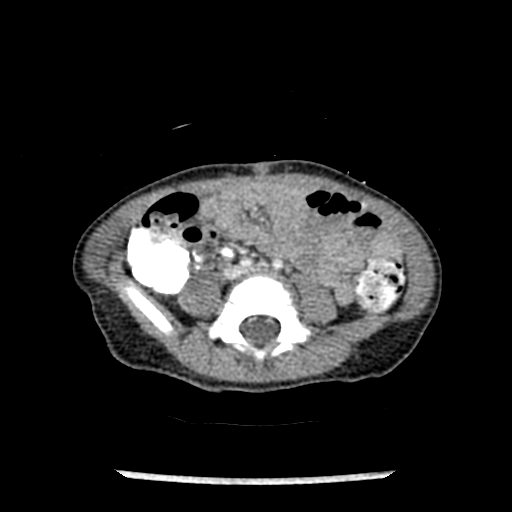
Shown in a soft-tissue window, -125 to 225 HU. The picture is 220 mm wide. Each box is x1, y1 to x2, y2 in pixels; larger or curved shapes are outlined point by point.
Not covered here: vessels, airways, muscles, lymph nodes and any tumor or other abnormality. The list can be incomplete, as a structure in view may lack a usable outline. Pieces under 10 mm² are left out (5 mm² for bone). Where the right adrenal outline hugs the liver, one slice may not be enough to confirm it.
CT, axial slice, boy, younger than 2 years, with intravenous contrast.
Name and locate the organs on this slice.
The large intestine is at outline [174, 189, 195, 192, 202, 205, 190, 221, 169, 234, 176, 244, 188, 251, 190, 257, 189, 275, 180, 290, 173, 294, 161, 293, 133, 277, 127, 259, 127, 246, 129, 231, 136, 217, 156, 198]; x1=354 y1=255 x2=406 y2=314; about 14.2 cm² on this slice. Small intestine: outline [243, 183, 342, 189, 384, 219, 401, 247, 404, 260, 393, 255, 367, 254, 352, 282, 353, 300, 344, 305, 339, 303, 330, 285, 308, 275, 290, 258, 264, 253, 240, 239, 227, 240, 236, 253, 233, 260, 216, 260, 213, 268, 206, 271, 195, 269, 191, 250, 176, 242, 171, 235, 198, 216, 207, 198]; about 27.8 cm² on this slice. The skeleton is at outline [131, 286, 135, 288, 162, 314, 171, 326, 171, 329, 168, 332, 162, 331, 136, 306, 125, 289]; outline [255, 276, 271, 278, 281, 284, 289, 295, 290, 305, 296, 312, 297, 320, 309, 332, 303, 341, 293, 343, 291, 349, 276, 355, 272, 352, 280, 344, 277, 338, 281, 324, 272, 315, 252, 314, 240, 322, 238, 331, 247, 344, 240, 345, 243, 350, 237, 348, 232, 342, 225, 342, 219, 336, 210, 336, 210, 329, 219, 318, 233, 289, 244, 280]; x1=255 y1=351 x2=264 y2=358. Outer skin contour: outline [280, 159, 311, 161, 342, 172, 399, 204, 425, 230, 439, 258, 441, 291, 435, 312, 413, 350, 396, 367, 373, 378, 270, 392, 209, 391, 133, 368, 117, 359, 107, 347, 74, 274, 76, 247, 86, 229, 125, 196, 183, 170, 213, 163].